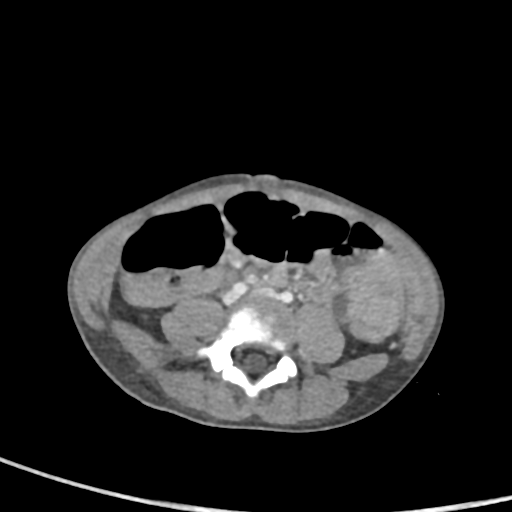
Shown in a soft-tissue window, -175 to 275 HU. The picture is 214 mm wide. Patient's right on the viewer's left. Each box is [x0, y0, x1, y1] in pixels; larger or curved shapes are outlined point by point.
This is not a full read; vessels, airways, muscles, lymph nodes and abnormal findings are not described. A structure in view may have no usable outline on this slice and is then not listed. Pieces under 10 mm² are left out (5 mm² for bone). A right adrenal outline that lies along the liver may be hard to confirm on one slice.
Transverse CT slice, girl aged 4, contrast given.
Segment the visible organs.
- Small intestine: [260, 268, 289, 288]; outline 386,247 397,261 405,290 403,315 391,336 357,319 343,326 325,308 305,295 309,268 324,262 341,268 358,266 377,258
- Large intestine: outline 254,188 311,209 362,220 382,236 384,248 373,259 350,266 323,261 303,267 263,267 230,253 225,260 222,279 214,289 154,308 134,307 123,299 119,290 120,251 125,239 144,219 155,213 210,202; outline 353,321 360,321 374,327 380,331 386,337 386,339 382,342 376,343 362,341 354,338 348,331 348,325
- Skeleton: outline 244,308 252,310 256,318 267,327 269,337 266,341 245,341 235,345 230,350 232,364 243,373 252,385 272,371 285,356 294,363 296,370 295,374 289,376 285,381 262,388 253,396 248,395 240,385 224,379 222,374 212,367 210,359 199,353 201,349 211,346 219,339 228,327 232,316; [273, 341, 283, 349]
- Outer skin contour: outline 222,174 273,175 331,192 401,228 432,261 444,295 439,333 417,373 378,410 347,425 309,433 207,426 135,399 120,388 89,353 74,323 67,292 70,269 79,251 92,236 114,220 192,182